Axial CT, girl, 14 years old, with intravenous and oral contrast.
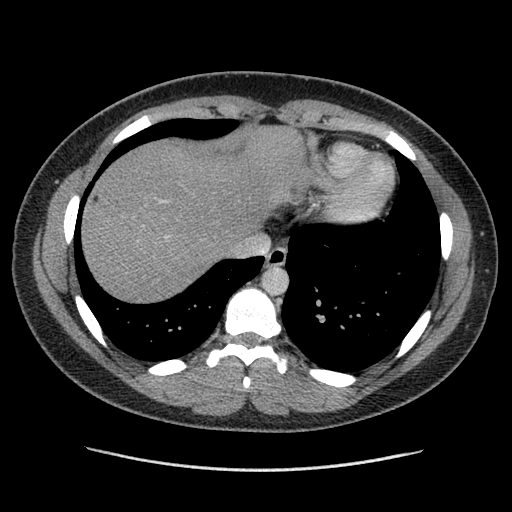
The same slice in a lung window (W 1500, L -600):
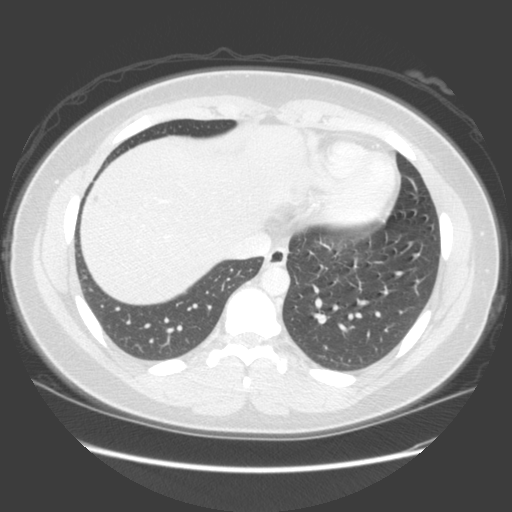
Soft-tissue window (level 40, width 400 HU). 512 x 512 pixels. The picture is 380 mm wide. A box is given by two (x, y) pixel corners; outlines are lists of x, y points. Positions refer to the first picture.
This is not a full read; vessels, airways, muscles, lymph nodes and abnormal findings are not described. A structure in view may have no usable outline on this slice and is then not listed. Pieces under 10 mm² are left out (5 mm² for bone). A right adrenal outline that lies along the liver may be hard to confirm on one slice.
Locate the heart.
Outline (338, 138) (372, 140) (391, 160) (394, 177) (389, 198) (372, 220) (338, 224) (315, 216) (307, 207) (304, 179) (312, 153).
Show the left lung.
Outline (398, 153) (421, 175) (437, 213) (439, 265) (433, 290) (413, 324) (386, 355) (353, 371) (323, 367) (293, 341) (282, 320) (282, 305) (290, 285) (286, 268) (288, 243) (294, 233) (308, 226) (351, 228) (384, 222) (400, 189) (400, 172) (396, 165) with a hole (317, 298) (322, 301) (319, 308) (315, 305) with a hole (316, 313) (326, 317) (322, 324) (314, 317).
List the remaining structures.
Right lung: outline (76, 233) (81, 255) (93, 280) (109, 296) (126, 304) (143, 306) (170, 300) (185, 292) (223, 260) (253, 258) (255, 274) (228, 297) (215, 326) (198, 345) (169, 359) (141, 359) (121, 349) (107, 335) (84, 298) (76, 271); outline (183, 118) (190, 118) (192, 120) (233, 120) (236, 122) (236, 125) (225, 133) (213, 137) (167, 135) (157, 139) (150, 139) (128, 149) (103, 166) (103, 162) (107, 156) (119, 144) (131, 136) (155, 124)
Liver: outline (259, 125) (279, 125) (297, 130) (303, 134) (306, 144) (307, 171) (303, 179) (265, 222) (167, 299) (127, 303) (104, 289) (92, 274) (82, 245) (84, 206) (102, 174) (121, 157) (145, 144) (167, 139) (200, 144) (222, 143)
Spinal canal: outline (249, 332) (256, 334) (258, 336) (258, 339) (255, 344) (246, 347) (241, 343) (240, 339) (243, 334)
Esophagus: outline (278, 248) (285, 249) (285, 258) (283, 263) (280, 265) (263, 268) (268, 253)
Skeleton: outline (75, 196) (78, 199) (78, 207) (73, 234) (68, 242) (66, 240) (64, 233) (63, 221) (67, 205) (70, 200); outline (77, 297) (79, 297) (85, 303) (99, 325) (101, 337) (104, 342) (103, 343) (101, 343) (94, 336) (80, 315) (76, 303); outline (143, 116) (146, 116) (150, 123) (147, 126) (119, 141) (114, 141) (115, 137) (123, 129); outline (168, 360) (179, 360) (184, 364) (185, 367) (179, 371) (165, 375) (154, 374) (149, 370) (157, 364); outline (229, 343) (242, 345) (247, 349) (251, 349) (256, 346) (269, 346) (277, 356) (277, 360) (274, 361) (269, 357) (257, 357) (247, 365) (236, 355) (225, 355) (219, 357) (215, 365) (211, 367) (209, 366) (207, 360) (210, 353) (214, 350) (218, 351) (223, 349); outline (245, 289) (258, 290) (269, 299) (274, 308) (275, 320) (280, 327) (276, 334) (265, 338) (252, 331) (232, 335) (226, 330) (227, 310) (230, 301) (236, 294); (243, 377)-(250, 387); (277, 361)-(286, 373); outline (314, 369) (328, 370) (341, 374) (346, 374) (351, 376) (354, 380) (350, 384) (345, 386) (333, 386) (316, 379) (310, 373) (311, 370); outline (390, 132) (393, 132) (398, 135) (409, 146) (415, 156) (413, 159) (402, 153) (386, 140); outline (426, 312) (429, 312) (429, 318) (420, 336) (410, 348) (401, 355) (398, 355) (405, 337); outline (442, 214) (445, 214) (449, 218) (452, 226) (452, 244) (446, 258) (442, 254) (440, 231) (440, 217)
Outer skin contour: outline (232, 70) (327, 78) (384, 96) (439, 133) (475, 177) (495, 226) (495, 288) (483, 328) (470, 351) (446, 378) (420, 397) (380, 415) (318, 431) (251, 433) (196, 429) (143, 417) (93, 396) (64, 375) (32, 335) (14, 290) (12, 244) (16, 217) (24, 195) (47, 157) (83, 122) (130, 94) (183, 76)